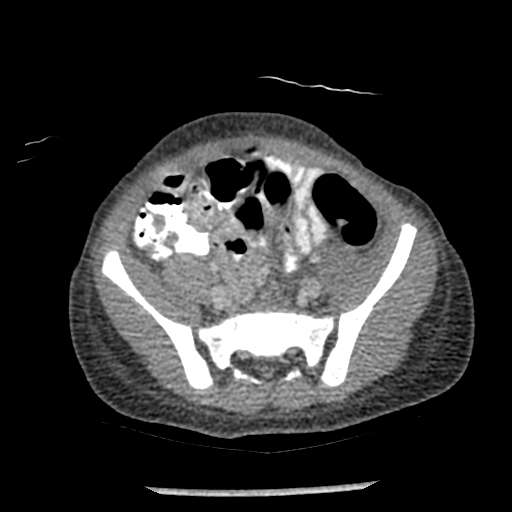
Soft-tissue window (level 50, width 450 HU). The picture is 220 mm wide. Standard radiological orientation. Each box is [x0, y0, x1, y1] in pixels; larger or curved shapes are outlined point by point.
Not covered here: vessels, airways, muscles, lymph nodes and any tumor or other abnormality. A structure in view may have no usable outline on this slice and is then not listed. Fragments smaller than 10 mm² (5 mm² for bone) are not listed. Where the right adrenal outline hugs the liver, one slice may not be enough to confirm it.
Pediatric CT, axial slice, 3 y, girl, with intravenous and oral contrast.
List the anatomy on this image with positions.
[{"structure": "large intestine", "location": ["outline 142,202 147,210 163,227 173,248 174,253 163,262 158,262 146,255 135,245 132,240 131,230 133,221", "outline 274,168 281,169 287,174 292,185 291,197 288,203 267,222 264,230 260,232 250,231 240,225 232,217 232,210 245,196 252,194 259,196 269,171", "outline 327,171 334,171 347,177 376,208 380,217 380,229 375,240 368,246 355,249 344,244 317,211 310,196 310,189 313,180"], "area": "about 13.5 cm² on this slice"},
{"structure": "small intestine", "location": ["outline 251,143 262,144 275,154 323,169 312,177 307,194 328,231 290,273 285,272 271,220 289,205 294,195 294,182 284,168 271,165 259,192 242,195 229,209 229,216 236,225 257,235 268,231 270,237 273,273 240,285 222,278 216,259 177,252 166,227 146,205 145,197 167,174"], "area": "about 26.6 cm² on this slice"},
{"structure": "skeleton", "location": ["outline 114,250 117,252 130,281 143,298 164,317 191,329 195,350 204,360 212,380 209,386 199,389 190,384 177,350 163,327 142,305 103,273 104,259 108,252", "outline 256,312 303,314 315,319 332,318 333,326 325,337 317,362 310,366 304,350 299,346 290,346 279,355 255,355 246,349 237,349 229,355 229,365 220,368 213,360 208,345 200,338 199,330 219,325 237,315", "[287, 371, 299, 379]", "outline 407,223 413,226 416,232 406,262 398,277 372,306 362,324 351,351 343,381 330,386 321,377 327,359 338,339 340,316 360,305 376,286 394,252 401,227"]},
{"structure": "outer skin contour", "location": ["outline 223,112 275,112 310,122 371,170 410,190 430,208 464,264 473,297 471,354 462,374 448,389 412,407 336,431 236,439 209,437 138,421 118,413 96,394 77,359 68,313 72,273 94,213 112,187 161,138 187,122"]}]